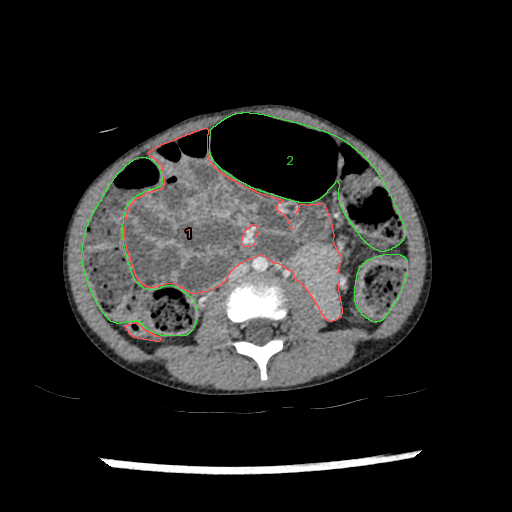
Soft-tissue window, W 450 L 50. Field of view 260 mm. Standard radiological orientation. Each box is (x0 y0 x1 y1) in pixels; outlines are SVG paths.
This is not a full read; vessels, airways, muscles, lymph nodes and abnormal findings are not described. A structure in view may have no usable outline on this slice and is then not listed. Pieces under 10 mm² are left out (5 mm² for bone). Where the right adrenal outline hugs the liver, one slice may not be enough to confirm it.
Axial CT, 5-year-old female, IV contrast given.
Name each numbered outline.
1: small bowel
2: large bowel
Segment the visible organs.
Small bowel: outline M203 128L208 129L207 154L212 164L236 182L283 200L276 208L287 217L291 228L295 227V213L300 204H325L332 224L333 242L341 256L338 267L340 317L332 321L324 318L293 273L262 255L240 263L217 287L197 293L186 291L174 283L148 287L137 279L125 245L126 214L136 198L164 184L162 167L148 152L160 144Z with a hole M253 224L258 232L255 242L244 246L241 242L243 233Z; (126 322 161 341)
Large bowel: outline M137 157L149 158L157 164L162 183L134 197L125 209L122 238L127 260L133 277L144 288L172 285L193 299L197 319L186 335H160L135 320L110 321L97 305L84 274L81 252L88 221L116 174Z; outline M242 112L311 126L354 147L375 168L389 191L405 229L403 240L385 251L368 245L340 206L337 181L319 199L298 202L250 187L222 170L210 156V129L224 118Z; outline M383 254H400L404 256L407 260V274L401 291L391 309L382 320L375 322L362 315L356 307L354 286L356 274L362 263Z
Bone: outline M245 285L256 288H276L280 298L279 308L283 310L284 315L277 319L257 316L250 317L242 321H233L227 312L228 300L235 289Z; outline M273 340H279L281 342V348L271 355L268 359L265 366L266 377L262 378L260 374V368L257 362L253 358L240 353L236 349V344L238 342H248L256 346H263Z
Body surface (skin): outline M265 105L299 110L339 127L382 157L402 178L423 218L431 252L430 286L421 314L407 335L379 358L347 375L310 387L208 395L175 389L137 375L106 356L86 335L72 311L63 274L64 241L72 214L85 190L99 175L150 138L203 114Z